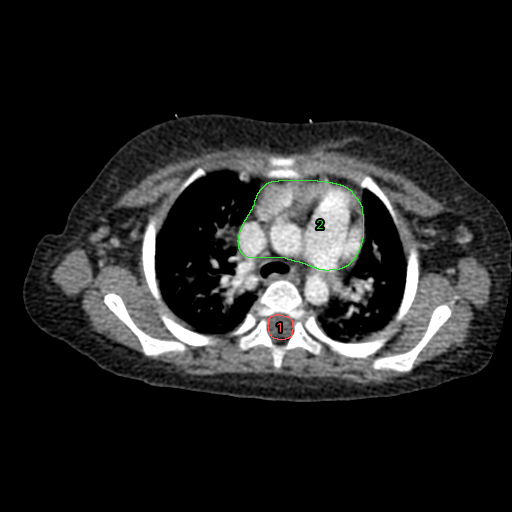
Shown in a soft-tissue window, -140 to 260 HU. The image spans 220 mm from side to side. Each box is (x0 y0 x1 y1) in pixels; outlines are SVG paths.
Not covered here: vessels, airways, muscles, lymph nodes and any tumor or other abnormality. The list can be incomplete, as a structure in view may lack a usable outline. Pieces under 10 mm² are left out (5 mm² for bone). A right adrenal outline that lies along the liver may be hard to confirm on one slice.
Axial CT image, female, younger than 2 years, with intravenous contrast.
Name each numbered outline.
1: spinal canal
2: heart
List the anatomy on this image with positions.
- Right lung: outline M224 169L234 172L243 182H254L255 193L245 215L222 236L226 258L219 275L220 296L225 306L244 294H249L253 300L242 320L234 327L210 333L200 331L178 317L164 300L156 273V239L171 207L183 191L208 173Z; 19.8 cm²
- Heart: outline M278 180L326 181L352 191L362 206L363 238L356 256L348 265L324 270L284 257H247L240 252L238 234L257 193L266 183Z; 17.0 cm²
- Esophagus: (264 272 300 284)
- Spinal canal: outline M276 314L288 316L291 318L293 329L290 337L285 339H277L271 337L269 334L268 318Z
- Left lung: outline M366 191L382 202L395 225L405 257V284L396 312L382 328L341 340L325 331L320 315L335 299L348 304L352 310L365 301L371 287L369 278H348L364 242L362 198Z; 11.6 cm²
- Bones: outline M109 293H113L120 297L129 317L139 330L151 338L157 340L178 342L182 344L184 348L182 350H169L157 354H147L144 351L143 346L137 335L105 303L104 298Z; outline M152 223L154 228L153 268L155 286L158 296L157 297L152 293L146 280L142 258L144 238L149 226Z; outline M163 316L170 319L183 328L207 338L208 343L202 345H191L182 341L176 337L167 327L162 318Z; (236 314 254 333); (240 320 273 348); outline M280 281H286L293 285L301 299V305L297 308L301 309L303 312L297 318L291 317L287 313L279 311L269 315H263L260 313L261 310L267 306L261 302L262 297L267 291L268 292L270 290L269 288L273 283Z; (270 169 296 176); (272 159 292 165); (273 348 283 366); (286 322 319 353); outline M310 317H313L315 324L320 331L326 337L335 342L343 344H357L373 342L377 340L383 341L377 349L364 357L347 356L340 353L327 342L323 341L314 335L306 327V322Z; outline M367 177L385 196L391 207V211L393 213L392 214L386 204L378 195L367 186L362 185V182Z; outline M441 305H446L449 308L450 315L418 352L409 369L398 370L390 367H374V363L377 360L400 354H405L412 350L421 341L427 331L434 310Z; outline M413 252L415 254V259L417 263V286L413 300L408 310L400 318H398L406 288L408 264L410 256Z
- Skin surface: outline M208 113L283 122L373 121L404 130L439 152L510 224V304L486 362L465 377L402 395L347 401H274L167 388L129 379L102 368L40 328L30 316L24 300L26 274L40 242L62 224L100 170L130 139L160 122Z